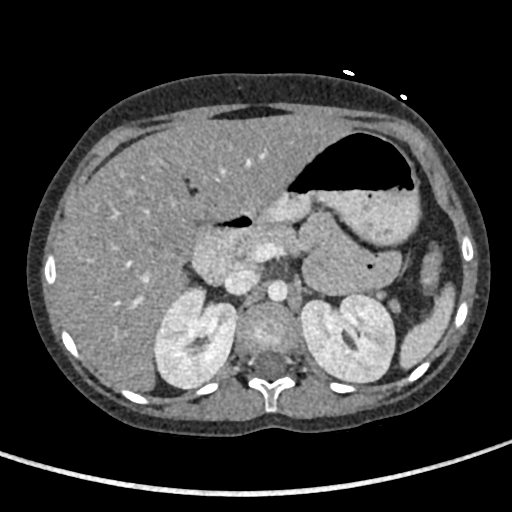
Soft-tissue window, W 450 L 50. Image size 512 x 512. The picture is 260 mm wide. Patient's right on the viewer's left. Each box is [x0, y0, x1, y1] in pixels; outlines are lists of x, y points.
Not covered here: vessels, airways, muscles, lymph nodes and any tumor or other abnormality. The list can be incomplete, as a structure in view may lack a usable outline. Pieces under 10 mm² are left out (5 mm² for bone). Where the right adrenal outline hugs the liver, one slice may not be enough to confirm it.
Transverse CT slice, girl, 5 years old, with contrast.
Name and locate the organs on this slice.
The liver is at outline 288,114 342,118 352,125 312,153 264,206 202,223 195,229 190,260 182,264 188,278 187,287 165,310 153,336 153,387 136,391 105,377 85,356 70,330 57,273 60,233 83,186 125,148 163,130 201,121. The right kidney is at outline 191,287 205,290 204,308 215,302 228,303 234,308 237,317 231,346 221,367 201,385 181,388 162,378 154,359 153,347 165,313. Duodenum at outline 242,212 247,212 255,221 239,240 226,248 232,268 220,284 211,285 192,266 196,231 203,225. The pancreas is at outline 272,222 287,223 291,226 296,235 300,252 296,255 290,255 278,242 261,241 258,242 253,249 253,268 237,269 228,253 228,248 238,243 253,226; [376, 291, 385, 298]; [389, 299, 399, 311]. Stomach at outline 358,130 373,132 394,142 414,168 421,209 417,226 408,239 387,246 369,243 316,199 311,201 307,213 300,220 256,220 251,211 264,208 308,159 330,142. Spinal canal at [254, 349, 284, 379]. Small intestine at outline 313,206 325,209 337,225 366,251 398,249 401,267 396,277 390,283 364,293 332,295 309,287 302,273 302,264 308,253 301,248 298,231. Left kidney: outline 352,295 378,301 392,321 394,349 391,360 385,373 374,381 351,382 331,375 313,357 304,336 301,313 307,302 321,300 337,310 338,305. Spleen: outline 448,282 451,282 455,287 455,299 451,316 442,336 421,360 408,369 403,369 400,362 400,355 402,343 406,334 430,314. Large intestine: [420, 239, 443, 296]. Skeleton: [45, 256, 56, 283]; [62, 332, 77, 356]; [122, 390, 146, 403]; [197, 383, 217, 394]; outline 285,377 291,379 294,384 291,387 282,389 277,394 275,399 275,409 272,411 268,411 265,407 263,400 264,395 260,390 251,387 249,385 249,382 254,378 258,378 264,380 269,384 272,384 276,380; [330, 383, 353, 392]; [408, 363, 428, 380]; [455, 303, 467, 326]; [462, 238, 472, 260]. Outer skin contour: outline 226,73 318,74 346,78 383,90 422,117 465,178 481,212 487,235 487,306 481,327 465,359 445,386 421,405 355,429 320,435 279,429 225,439 159,435 134,429 103,411 69,381 48,352 30,307 26,262 36,212 57,170 91,124 118,102 173,80.